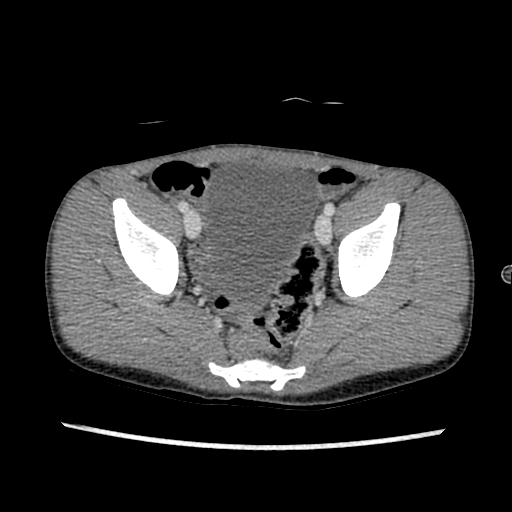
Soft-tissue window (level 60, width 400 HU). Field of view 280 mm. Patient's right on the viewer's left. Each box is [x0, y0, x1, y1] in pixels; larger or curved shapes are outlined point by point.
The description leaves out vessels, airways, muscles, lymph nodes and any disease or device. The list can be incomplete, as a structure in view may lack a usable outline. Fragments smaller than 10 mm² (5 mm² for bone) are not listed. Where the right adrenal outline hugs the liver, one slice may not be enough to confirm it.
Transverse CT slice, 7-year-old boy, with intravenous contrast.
Structures:
- Small intestine: [150, 158, 214, 206]; outline 201,236 204,237 205,269 213,286 224,296 238,304 246,306 258,305 259,307 247,309 234,320 223,318 211,307 206,298 202,284 190,265 187,253 187,243; [318, 164, 359, 199]
- Urinary bladder: outline 238,160 306,171 317,184 315,211 305,236 272,292 254,303 243,303 223,293 214,283 207,263 204,191 218,166
- Rectum: [227, 313, 283, 359]
- Large intestine: outline 310,237 315,240 321,256 315,295 296,337 292,341 286,342 272,330 266,317 266,307 276,294 300,249
- Skeleton: outline 118,198 125,200 130,211 138,219 174,245 178,255 178,276 169,294 155,292 138,278 126,263 119,246 113,214 113,202; outline 253,360 264,362 267,368 275,365 282,369 289,370 303,366 305,370 300,377 293,377 286,381 281,389 274,390 271,387 275,382 274,379 247,379 242,381 239,378 239,386 234,387 230,385 222,376 212,373 208,365 210,362 212,362 217,366 225,368; outline 393,202 399,205 399,215 390,263 382,278 371,289 357,297 349,296 344,291 339,277 339,246 347,235 371,223 381,215 387,203
- Outer skin contour: outline 223,143 305,149 350,160 410,168 442,184 461,208 469,230 474,262 471,332 457,362 433,377 359,399 329,405 285,406 247,400 203,399 150,389 92,373 68,360 52,335 44,279 48,233 66,193 84,175 104,166 145,159 168,159 195,148